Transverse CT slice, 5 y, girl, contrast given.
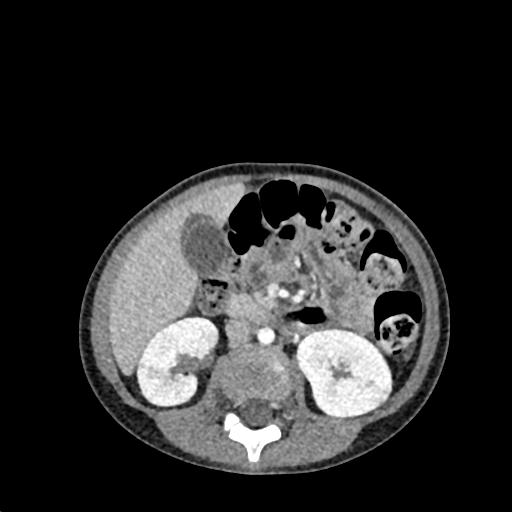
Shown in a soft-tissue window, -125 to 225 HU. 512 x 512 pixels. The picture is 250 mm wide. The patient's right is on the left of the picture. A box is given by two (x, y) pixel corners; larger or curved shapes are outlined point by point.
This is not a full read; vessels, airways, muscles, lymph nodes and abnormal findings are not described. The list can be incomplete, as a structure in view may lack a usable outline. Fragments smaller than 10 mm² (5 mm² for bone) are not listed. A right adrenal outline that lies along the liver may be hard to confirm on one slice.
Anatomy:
- Liver: outline (237, 183) (241, 183) (243, 189) (222, 222) (212, 212) (202, 209) (188, 210) (179, 219) (176, 227) (179, 255) (197, 279) (193, 296) (180, 316) (159, 328) (147, 340) (133, 371) (129, 375) (124, 374) (112, 349) (110, 306) (114, 284) (126, 257) (140, 237) (167, 213) (198, 195)
- Right kidney: outline (192, 317) (210, 321) (217, 328) (217, 340) (213, 347) (205, 351) (175, 355) (176, 363) (169, 367) (168, 371) (176, 377) (195, 376) (196, 389) (186, 401) (167, 406) (156, 405) (144, 396) (140, 388) (137, 375) (140, 357) (158, 332) (175, 322)
- Gallbladder: outline (194, 211) (211, 214) (219, 223) (225, 237) (226, 255) (223, 266) (217, 273) (210, 276) (201, 275) (191, 269) (182, 257) (180, 250) (178, 238) (180, 223) (186, 214)
- Large intestine: outline (249, 189) (257, 191) (262, 217) (270, 234) (261, 257) (245, 273) (242, 288) (228, 296) (221, 312) (210, 316) (204, 315) (196, 302) (199, 282) (202, 278) (218, 275) (224, 269) (231, 254) (226, 235) (228, 217) (238, 199); outline (332, 199) (348, 203) (364, 220) (387, 230) (409, 259) (409, 268) (400, 287) (421, 295) (423, 317) (414, 343) (399, 355) (387, 355) (374, 341) (372, 300) (360, 286) (357, 276) (362, 248) (340, 256) (323, 256) (316, 248) (316, 238) (323, 228) (323, 213)
- Duodenum: outline (237, 292) (246, 294) (262, 310) (275, 314) (279, 318) (279, 323) (276, 325) (266, 325) (253, 321) (247, 317) (235, 317) (229, 315) (226, 311) (228, 299) (232, 294)
- Spinal canal: (241, 399)-(271, 425)
- Small intestine: outline (275, 178) (309, 182) (327, 194) (314, 248) (321, 257) (341, 260) (354, 268) (357, 285) (369, 298) (370, 329) (367, 333) (341, 326) (306, 333) (288, 333) (282, 329) (281, 310) (320, 298) (316, 275) (298, 251) (293, 258) (299, 275) (296, 282) (278, 280) (255, 285) (249, 281) (248, 276) (264, 256) (272, 234) (263, 214) (259, 189) (264, 182)
- Pancreas: (253, 292)-(278, 309)
- Left kidney: outline (329, 329) (361, 336) (385, 360) (391, 376) (391, 390) (385, 400) (370, 411) (352, 416) (335, 416) (322, 410) (316, 403) (310, 381) (298, 363) (297, 350) (309, 335)
- Skeleton: outline (229, 414) (233, 414) (236, 416) (239, 422) (244, 427) (252, 431) (260, 430) (273, 424) (279, 429) (280, 436) (276, 440) (266, 443) (261, 448) (257, 460) (251, 461) (248, 458) (248, 451) (246, 447) (241, 442) (232, 439) (229, 436) (230, 431) (228, 429) (225, 429) (226, 417)
- Outer skin contour: outline (239, 162) (317, 165) (360, 180) (391, 200) (413, 221) (427, 240) (443, 275) (449, 305) (449, 341) (443, 367) (429, 397) (414, 417) (389, 439) (333, 467) (303, 473) (259, 475) (221, 471) (182, 461) (146, 444) (123, 428) (100, 403) (84, 372) (78, 336) (81, 303) (90, 275) (111, 239) (132, 216) (173, 185) (203, 170)